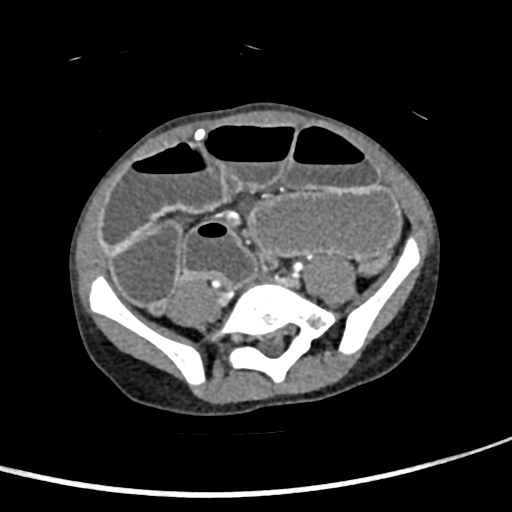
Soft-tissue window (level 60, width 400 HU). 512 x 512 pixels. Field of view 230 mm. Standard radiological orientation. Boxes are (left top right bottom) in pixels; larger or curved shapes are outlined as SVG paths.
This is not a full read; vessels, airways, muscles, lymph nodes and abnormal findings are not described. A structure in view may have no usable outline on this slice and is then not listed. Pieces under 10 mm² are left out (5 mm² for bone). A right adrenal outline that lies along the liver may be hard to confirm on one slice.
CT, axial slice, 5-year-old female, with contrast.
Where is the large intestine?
At (148 301 166 316); (176 273 205 285); (258 253 278 271); (356 254 391 275).
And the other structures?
- Small intestine: outline M235 122L311 123L331 128L347 137L378 164L382 183L397 200L401 230L396 242L385 251L359 258L331 252L288 257L259 249L249 232L248 214L256 204L295 189L283 182L265 189L237 193L205 211L165 214L167 219L185 230L209 220L227 224L249 249L257 264V272L248 282L234 288L209 273L184 270L177 275L164 298L148 305L131 302L116 284L99 241L100 215L112 184L136 158L175 142L191 140L212 126Z
- Bones: outline M100 276L106 281L120 302L144 325L165 338L193 348L198 353L204 375L202 382L198 384L190 383L175 363L149 340L114 319L92 310L90 306L91 287L92 283Z; outline M260 285L283 288L334 317V321L310 341L308 349L288 368L280 382L258 369L235 368L230 355L237 348L250 347L268 358H278L300 334L301 328L297 324L288 322L273 331L260 334L222 332L239 299L248 290Z; outline M411 238L415 242L418 250V262L380 308L361 346L351 353H344L339 348L346 329L348 316L374 295L385 283L395 269L408 240Z
- Skin surface: outline M255 103L292 106L354 130L387 150L415 179L432 208L439 236L437 288L429 318L418 341L397 366L372 381L324 399L217 417L181 415L143 405L127 396L106 376L90 357L80 336L69 274L70 245L77 220L107 170L153 129L181 116Z